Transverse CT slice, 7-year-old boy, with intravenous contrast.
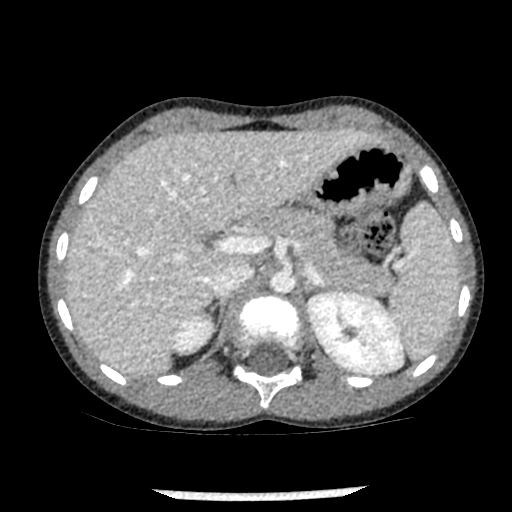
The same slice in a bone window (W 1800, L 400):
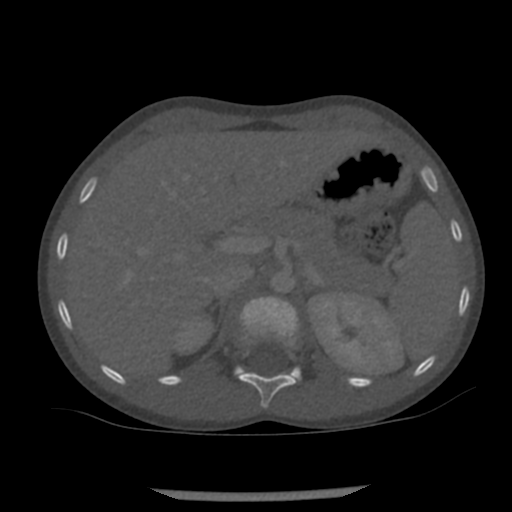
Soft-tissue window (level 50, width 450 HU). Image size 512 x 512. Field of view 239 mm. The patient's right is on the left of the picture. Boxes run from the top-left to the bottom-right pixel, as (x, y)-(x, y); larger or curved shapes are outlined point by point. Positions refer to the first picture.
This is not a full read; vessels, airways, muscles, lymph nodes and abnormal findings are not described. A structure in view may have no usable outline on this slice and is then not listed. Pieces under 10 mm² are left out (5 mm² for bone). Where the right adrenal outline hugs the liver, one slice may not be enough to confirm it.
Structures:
[{"structure": "spinal canal", "location": ["outline (261, 346) (276, 347) (285, 355) (287, 358) (287, 362) (281, 370) (271, 374) (265, 374) (253, 369) (249, 365) (247, 360) (249, 353) (255, 348)"]},
{"structure": "liver", "location": ["outline (332, 129) (367, 132) (380, 138) (385, 145) (369, 144) (356, 148) (336, 162) (302, 195) (203, 239) (208, 250) (250, 256) (251, 259) (222, 269) (211, 285) (211, 303) (173, 329) (170, 337) (172, 361) (166, 372) (146, 376) (125, 373) (87, 348) (73, 323) (65, 294) (69, 241) (86, 205) (124, 156) (153, 138) (171, 133)"]},
{"structure": "spleen", "location": ["outline (421, 198) (435, 208) (451, 236) (459, 259) (460, 277) (456, 309) (447, 331) (428, 354) (412, 361) (408, 358) (387, 300) (399, 276) (402, 261) (400, 229) (409, 208)"]},
{"structure": "stomach", "location": ["outline (369, 146) (392, 150) (407, 163) (411, 171) (411, 186) (404, 195) (356, 215) (326, 214) (301, 202) (337, 164) (359, 149)"]},
{"structure": "pancreas", "location": ["outline (284, 208) (295, 208) (329, 218) (334, 223) (333, 239) (342, 251) (364, 258) (369, 265) (379, 266) (386, 276) (393, 277) (387, 293) (375, 296) (349, 289) (328, 288) (319, 270) (302, 257) (303, 248) (297, 241) (282, 234) (240, 225) (255, 216)"]},
{"structure": "large intestine", "location": ["outline (381, 208) (387, 208) (393, 215) (396, 224) (396, 234) (385, 255) (378, 262) (370, 263) (363, 255) (343, 249) (337, 242) (336, 233) (342, 227) (350, 225) (357, 218)"]},
{"structure": "right adrenal gland", "location": ["outline (224, 295) (226, 295) (228, 299) (221, 319) (214, 331) (219, 317) (220, 305) (218, 304) (212, 311) (210, 308)"]},
{"structure": "left adrenal gland", "location": ["(304, 285)-(316, 293)"]},
{"structure": "right kidney", "location": ["outline (199, 312) (207, 312) (213, 318) (214, 328) (210, 338) (203, 346) (193, 353) (185, 355) (174, 353) (171, 346) (171, 340) (175, 330) (186, 318)"]},
{"structure": "left kidney", "location": ["outline (327, 291) (360, 294) (378, 301) (386, 309) (404, 349) (404, 360) (397, 369) (383, 374) (356, 373) (327, 355) (307, 310) (307, 301) (312, 295)"]},
{"structure": "bones", "location": ["(56, 233)-(68, 260)", "(57, 299)-(72, 329)", "(79, 177)-(97, 203)", "(100, 364)-(125, 384)", "(158, 375)-(181, 385)", "outline (238, 366) (246, 372) (253, 372) (264, 377) (271, 377) (281, 373) (288, 374) (297, 366) (300, 370) (301, 378) (297, 380) (295, 383) (279, 389) (272, 396) (268, 402) (267, 407) (263, 407) (260, 404) (262, 398) (258, 390) (251, 384) (239, 379) (234, 373) (236, 367)", "outline (261, 296) (278, 298) (295, 308) (299, 325) (297, 331) (294, 333) (296, 337) (293, 345) (286, 345) (282, 340) (275, 337) (274, 331) (269, 331) (269, 335) (267, 336) (259, 334) (254, 336) (249, 334) (245, 339) (241, 338) (248, 330) (243, 330) (245, 326) (242, 325) (240, 320) (240, 313) (247, 302)", "(347, 376)-(371, 387)", "(413, 355)-(436, 376)", "(420, 166)-(438, 192)", "(449, 219)-(462, 241)", "(458, 286)-(470, 315)"]},
{"structure": "skin surface", "location": ["outline (327, 96) (369, 100) (406, 121) (442, 161) (469, 210) (481, 248) (483, 296) (471, 339) (452, 371) (423, 398) (382, 421) (329, 431) (266, 422) (213, 432) (185, 433) (136, 419) (92, 393) (71, 372) (54, 346) (42, 315) (38, 288) (44, 230) (58, 197) (77, 168) (122, 122) (157, 102) (200, 97) (239, 104) (278, 105)"]}]